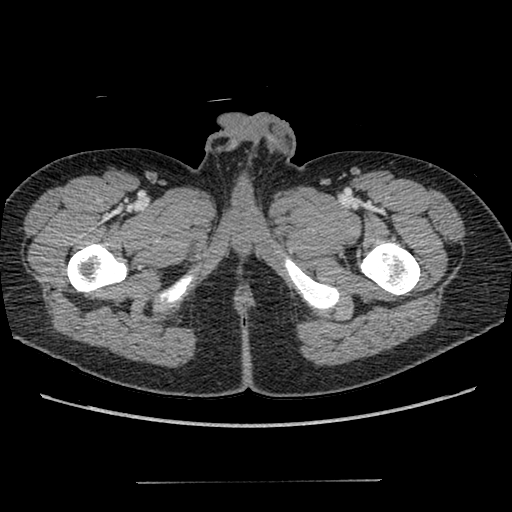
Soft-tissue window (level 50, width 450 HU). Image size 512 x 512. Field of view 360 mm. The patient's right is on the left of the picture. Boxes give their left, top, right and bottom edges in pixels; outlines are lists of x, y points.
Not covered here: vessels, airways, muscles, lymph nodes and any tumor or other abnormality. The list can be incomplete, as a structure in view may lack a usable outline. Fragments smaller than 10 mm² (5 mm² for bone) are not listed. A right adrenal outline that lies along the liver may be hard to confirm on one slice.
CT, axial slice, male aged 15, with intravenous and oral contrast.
Structures:
- Right proximal femur: left=67, top=244, right=125, bottom=291
- Gonad (testis): outline (263, 112) (268, 112) (281, 118) (293, 130) (296, 146) (291, 155) (277, 151) (263, 139) (242, 142) (226, 152) (211, 152) (206, 148) (205, 142) (211, 134) (228, 129)
- Rectum: left=236, top=306, right=257, bottom=331
- Left proximal femur: left=362, top=243, right=419, bottom=294
- Other bones: outline (188, 276) (191, 278) (190, 281) (186, 286) (184, 292) (176, 300) (169, 301) (166, 296) (162, 296) (164, 292) (167, 292) (178, 282); outline (286, 260) (290, 260) (294, 263) (315, 282) (335, 288) (339, 294) (338, 300) (332, 306) (326, 308) (319, 308) (310, 304) (290, 277) (286, 267)
- Skin surface: outline (268, 111) (294, 130) (295, 157) (300, 162) (352, 150) (392, 152) (434, 164) (472, 189) (510, 234) (510, 295) (500, 321) (481, 335) (401, 375) (362, 389) (307, 399) (273, 399) (250, 392) (217, 399) (141, 393) (87, 375) (29, 347) (16, 337) (1, 295) (0, 239) (2, 213) (19, 184) (50, 162) (90, 150) (141, 148) (193, 165) (202, 158) (206, 137) (212, 134) (224, 114)